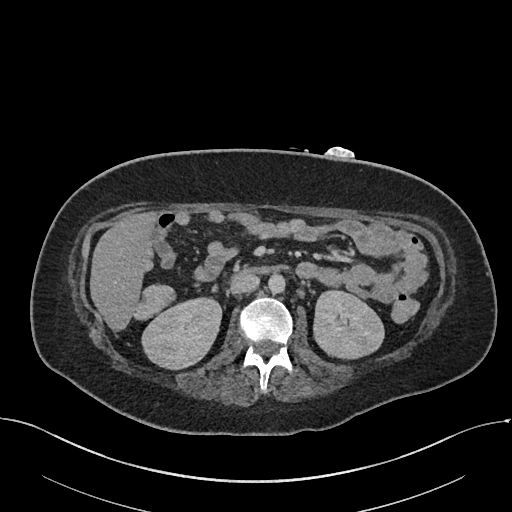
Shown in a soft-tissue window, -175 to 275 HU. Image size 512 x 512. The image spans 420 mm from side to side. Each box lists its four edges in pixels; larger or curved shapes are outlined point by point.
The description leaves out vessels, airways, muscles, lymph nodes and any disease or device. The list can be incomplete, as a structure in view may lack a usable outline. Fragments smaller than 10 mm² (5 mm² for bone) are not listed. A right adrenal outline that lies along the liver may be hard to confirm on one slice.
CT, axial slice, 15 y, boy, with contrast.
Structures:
[{"structure": "liver", "location": ["outline (149, 215) (154, 215) (155, 219) (146, 243) (139, 294) (128, 323) (115, 331) (107, 324) (91, 296) (90, 278) (94, 251) (102, 236) (116, 224)"]},
{"structure": "large bowel", "location": ["left=133, top=284, right=176, bottom=322", "left=391, top=293, right=419, bottom=323"]},
{"structure": "right kidney", "location": ["outline (196, 297) (211, 298) (218, 302) (222, 309) (219, 329) (211, 347) (202, 358) (184, 369) (170, 370) (156, 365) (146, 356) (142, 347) (143, 331) (166, 309)"]},
{"structure": "small bowel", "location": ["outline (163, 212) (189, 212) (191, 216) (189, 222) (186, 225) (174, 222) (165, 235) (165, 241) (177, 252) (176, 259) (172, 267) (169, 269) (162, 268) (160, 266) (160, 256) (155, 250) (153, 253) (154, 266) (145, 273) (144, 268) (150, 235) (157, 218)", "outline (215, 241) (220, 241) (223, 248) (236, 244) (239, 246) (240, 250) (239, 252) (232, 255) (224, 263) (221, 272) (216, 279) (207, 282) (198, 282) (195, 280) (193, 272) (207, 257) (209, 253) (208, 244)", "outline (213, 210) (244, 212) (270, 223) (298, 218) (309, 226) (326, 226) (348, 218) (363, 224) (386, 224) (394, 232) (408, 230) (423, 244) (429, 274) (414, 293) (400, 291) (389, 303) (365, 299) (345, 288) (327, 287) (316, 278) (300, 279) (296, 267) (300, 262) (308, 261) (344, 270) (365, 262) (378, 274) (389, 274) (394, 264) (404, 260) (399, 254) (392, 253) (386, 257) (366, 255) (358, 250) (349, 234) (337, 230) (311, 242) (286, 237) (262, 240) (237, 221) (209, 221) (207, 215) with a hole (371, 283) (373, 288) (369, 292) (358, 287)"]},
{"structure": "duodenum", "location": ["outline (282, 264) (288, 266) (288, 268) (273, 273) (264, 273) (258, 275) (241, 275) (234, 277) (229, 282) (228, 281) (228, 278) (232, 274) (245, 268) (253, 266) (273, 266)"]},
{"structure": "vertebral canal", "location": ["left=256, top=341, right=278, bottom=354"]},
{"structure": "left kidney", "location": ["outline (327, 290) (347, 292) (362, 300) (378, 315) (383, 325) (384, 337) (377, 350) (356, 359) (339, 359) (329, 355) (318, 345) (313, 335) (315, 305) (320, 295)"]},
{"structure": "bone", "location": ["left=240, top=298, right=291, bottom=343", "outline (250, 347) (252, 348) (252, 352) (257, 354) (265, 364) (270, 360) (272, 356) (277, 355) (280, 349) (284, 347) (286, 349) (289, 362) (291, 364) (291, 369) (290, 370) (281, 365) (275, 365) (270, 370) (267, 378) (267, 383) (265, 388) (263, 389) (260, 385) (259, 368) (254, 364) (244, 365) (246, 353)"]},
{"structure": "body surface (skin)", "location": ["outline (212, 148) (304, 150) (337, 158) (354, 158) (408, 172) (444, 192) (473, 225) (495, 287) (495, 332) (479, 364) (440, 387) (384, 403) (334, 427) (288, 435) (188, 435) (163, 431) (107, 407) (53, 371) (42, 360) (34, 344) (30, 326) (30, 294) (42, 245) (58, 211) (83, 184) (113, 166) (153, 154)"]}]